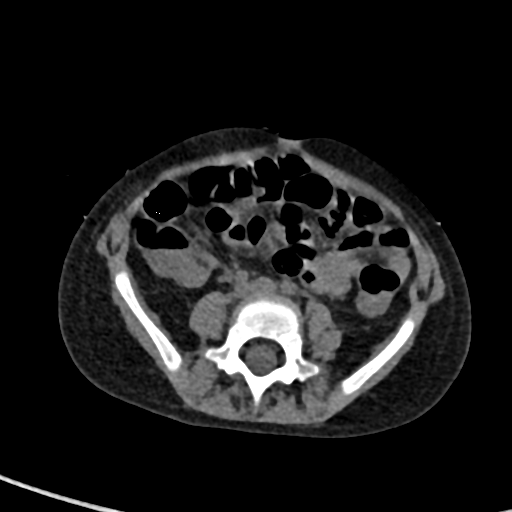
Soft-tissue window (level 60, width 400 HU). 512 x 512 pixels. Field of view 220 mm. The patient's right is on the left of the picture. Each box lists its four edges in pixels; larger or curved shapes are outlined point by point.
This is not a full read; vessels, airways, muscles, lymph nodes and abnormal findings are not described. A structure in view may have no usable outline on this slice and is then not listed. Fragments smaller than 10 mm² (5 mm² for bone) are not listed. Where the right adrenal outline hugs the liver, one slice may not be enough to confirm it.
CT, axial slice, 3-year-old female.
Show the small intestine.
Outline (281, 153) (302, 156) (313, 169) (378, 204) (404, 226) (410, 238) (410, 264) (403, 280) (392, 268) (369, 262) (359, 269) (345, 297) (322, 297) (291, 279) (281, 277) (260, 253) (228, 247) (217, 233) (209, 237) (190, 236) (177, 225) (149, 218) (141, 209) (145, 195) (172, 176) (203, 166); 41.2 cm².
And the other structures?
Large intestine: outline (141, 220) (151, 220) (178, 228) (193, 242) (217, 257) (223, 266) (212, 272) (204, 284) (195, 288) (186, 288) (174, 281) (156, 276) (133, 241) (134, 231); left=357, top=264, right=400, bottom=317; 10.2 cm²
Bones: outline (121, 273) (124, 273) (126, 275) (133, 295) (142, 311) (162, 333) (178, 354) (180, 362) (175, 369) (170, 369) (167, 366) (148, 331) (118, 289) (115, 280) (116, 276); outline (260, 301) (280, 304) (294, 313) (297, 333) (301, 340) (300, 356) (303, 360) (315, 364) (317, 371) (303, 379) (295, 377) (290, 383) (277, 379) (263, 390) (256, 401) (241, 372) (227, 373) (218, 367) (216, 361) (206, 356) (206, 353) (221, 348) (241, 311) (249, 304) with a hole (257, 335) (274, 338) (286, 353) (286, 363) (282, 367) (261, 377) (255, 376) (237, 356) (240, 346) (247, 339); outline (407, 320) (410, 320) (413, 323) (413, 327) (405, 341) (359, 387) (349, 393) (346, 393) (343, 388) (343, 382) (375, 358) (392, 341)
Skin surface: outline (234, 126) (265, 128) (293, 138) (327, 137) (346, 142) (394, 173) (442, 226) (467, 285) (471, 312) (470, 341) (454, 381) (442, 397) (420, 416) (384, 431) (343, 438) (201, 427) (164, 417) (106, 393) (87, 379) (72, 360) (60, 330) (58, 288) (68, 248) (84, 217) (112, 184) (139, 163) (190, 136)